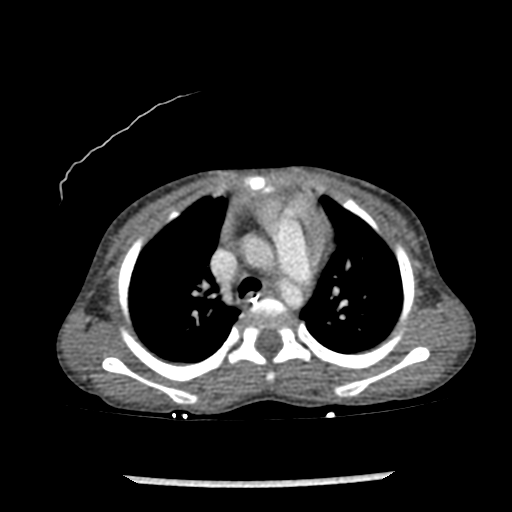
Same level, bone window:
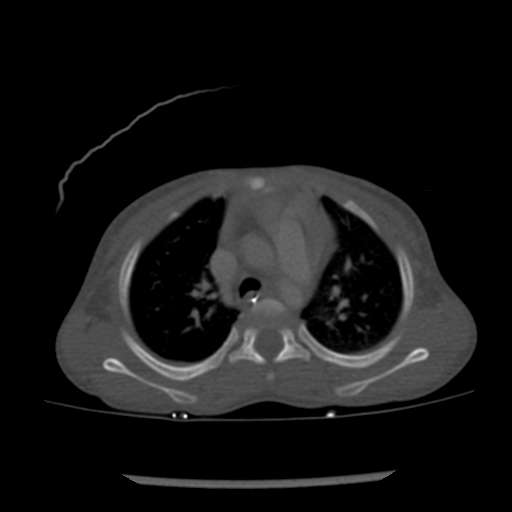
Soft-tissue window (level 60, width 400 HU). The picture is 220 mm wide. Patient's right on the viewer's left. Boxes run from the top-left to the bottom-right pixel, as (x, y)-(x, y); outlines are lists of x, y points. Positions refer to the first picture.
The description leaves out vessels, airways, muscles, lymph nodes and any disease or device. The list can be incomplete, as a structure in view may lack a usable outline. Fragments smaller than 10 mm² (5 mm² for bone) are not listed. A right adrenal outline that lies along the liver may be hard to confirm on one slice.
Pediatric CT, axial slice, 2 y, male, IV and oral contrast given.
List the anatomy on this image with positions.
Right lung: outline (204, 196) (221, 196) (226, 200) (217, 245) (209, 259) (217, 290) (207, 297) (219, 297) (239, 313) (224, 341) (210, 355) (199, 361) (172, 361) (150, 350) (136, 333) (128, 303) (130, 281) (144, 247) (166, 225) with a hole (203, 280) (210, 287) (194, 297) (191, 292) (194, 289) (200, 291) (199, 285). Esophagus: (243, 289)-(274, 305). Spinal canal: (256, 329)-(281, 353). Left lung: outline (324, 196) (360, 218) (387, 245) (397, 262) (401, 279) (401, 309) (389, 333) (375, 345) (351, 353) (323, 345) (300, 317) (337, 245) (334, 227) (321, 203). Thymus: outline (317, 207) (322, 211) (327, 219) (333, 237) (333, 246) (331, 252) (322, 265) (321, 262) (328, 247) (328, 239) (323, 224) (318, 215) (316, 209). Skeleton: outline (109, 357) (118, 359) (131, 372) (149, 382) (167, 388) (180, 390) (195, 396) (196, 399) (192, 403) (179, 403) (175, 401) (166, 392) (157, 387) (148, 385) (124, 373) (108, 371) (103, 367) (102, 364) (103, 361); outline (139, 240) (139, 250) (132, 267) (126, 289) (125, 312) (120, 302) (118, 286) (120, 269) (126, 255) (133, 245); outline (234, 327) (237, 330) (238, 338) (227, 349) (220, 363) (216, 367) (200, 375) (182, 381) (170, 379) (144, 363) (128, 346) (122, 333) (125, 332) (157, 360) (173, 366) (188, 366) (198, 364) (215, 354) (228, 339); (168, 212)-(177, 218); outline (250, 327) (255, 328) (257, 330) (253, 346) (255, 350) (264, 358) (265, 362) (256, 363) (248, 359) (239, 359) (234, 362) (231, 362) (228, 357) (229, 355) (242, 345) (244, 341) (244, 331); (246, 177)-(264, 189); (252, 298)-(284, 314); (268, 373)-(273, 379); outline (283, 328) (288, 328) (293, 333) (295, 341) (309, 352) (309, 359) (306, 360) (299, 357) (294, 357) (280, 362) (274, 361) (274, 358) (282, 349) (284, 344) (280, 333) (280, 330); outline (301, 324) (303, 324) (307, 332) (324, 348) (343, 355) (366, 354) (380, 348) (395, 337) (400, 337) (393, 347) (376, 362) (366, 367) (360, 368) (345, 367) (326, 361) (316, 355) (300, 338) (298, 334) (298, 329); outline (417, 347) (424, 347) (427, 349) (429, 355) (424, 360) (408, 364) (383, 377) (372, 381) (356, 394) (340, 395) (336, 392) (336, 389) (339, 387) (377, 376) (389, 370) (401, 362) (413, 349); outline (348, 200) (351, 200) (359, 208) (363, 210) (372, 219) (376, 226) (374, 227) (360, 215) (346, 207) (344, 204); outline (398, 248) (400, 248) (405, 253) (409, 261) (413, 276) (413, 298) (410, 308) (405, 317) (403, 318) (405, 296) (401, 269) (397, 254). Outer skin contour at outline (272, 166) (313, 166) (359, 178) (389, 192) (411, 210) (423, 227) (439, 271) (467, 309) (473, 323) (475, 339) (463, 366) (446, 383) (420, 397) (379, 405) (332, 404) (314, 409) (262, 400) (211, 415) (198, 415) (188, 409) (141, 411) (117, 407) (81, 389) (60, 363) (58, 336) (98, 245) (116, 217) (145, 194) (191, 174) (226, 168).